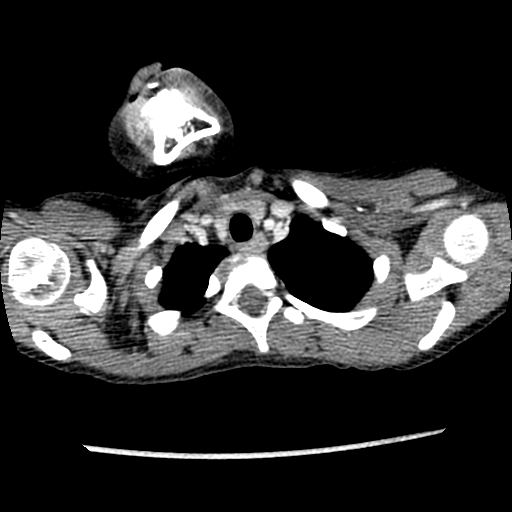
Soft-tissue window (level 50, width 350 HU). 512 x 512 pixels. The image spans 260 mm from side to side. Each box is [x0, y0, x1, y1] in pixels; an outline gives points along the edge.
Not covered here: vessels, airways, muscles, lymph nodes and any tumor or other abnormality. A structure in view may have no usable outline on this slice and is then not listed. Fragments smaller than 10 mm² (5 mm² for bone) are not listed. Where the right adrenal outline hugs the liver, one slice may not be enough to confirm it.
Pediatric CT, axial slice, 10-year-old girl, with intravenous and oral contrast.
Anatomy:
Vertebral canal at outline 246,286 256,286 264,293 266,297 266,304 262,311 247,312 240,307 237,297 240,291. Right lung: outline 185,244 196,244 202,247 220,246 225,251 225,254 209,274 207,286 202,296 203,302 197,308 186,313 180,309 169,309 160,301 164,289 164,271 177,248. The left lung is at outline 298,216 305,216 327,232 345,238 357,246 371,264 369,285 345,311 321,309 291,293 268,258 270,249 289,235 290,226. Esophagus at outline 259,231 263,232 267,236 269,241 265,250 257,253 242,253 237,251 239,245 246,243. Bone: outline 32,239 38,239 58,247 66,256 69,264 69,277 63,290 53,301 42,305 28,304 17,299 8,281 9,261 13,248 21,241; outline 39,330 47,334 56,343 64,347 68,351 68,355 63,359 58,359 49,355 41,349 32,337 33,334; outline 91,261 95,265 105,284 105,298 100,307 96,311 83,310 74,301 75,296 84,292 91,283 92,275 89,267 89,262; outline 172,203 175,205 175,211 171,220 154,239 147,243 142,243 141,240 143,232 150,220 161,209 168,204; [146, 267, 161, 287]; outline 163,91 177,94 191,106 214,118 219,126 215,133 190,142 168,163 158,163 154,158 154,122 148,108 148,101; outline 166,310 176,312 177,317 173,329 166,334 161,334 152,327 150,324 150,320 155,314; [207, 276, 219, 294]; outline 251,257 261,258 265,261 275,283 273,286 265,289 248,283 229,303 248,317 259,319 265,315 271,299 278,298 280,300 281,303 278,309 267,324 265,331 267,347 264,350 259,348 254,336 244,325 221,312 218,307 231,272 245,264; outline 289,297 296,298 314,308 325,312 356,312 371,309 373,311 373,315 360,327 354,329 343,329 321,319 308,316 304,316 300,322 296,323 291,321 285,315 286,310 292,306 288,298; outline 297,182 305,182 319,190 325,198 324,203 318,206 311,206 306,203 296,191 295,184; [324, 222, 345, 234]; [374, 256, 389, 280]; outline 437,258 463,271 465,273 465,278 461,281 449,283 419,299 413,299 410,296 406,286 407,276 425,273 431,267 434,260; outline 446,302 449,303 454,309 454,314 451,321 431,346 425,349 421,348 420,341 430,332 443,305; outline 463,216 472,216 479,220 487,233 487,243 483,252 475,259 465,263 450,255 444,241 444,236 448,227 455,220. Body surface (skin) at outline 150,64 191,72 221,99 233,125 233,141 223,163 227,171 253,167 337,171 399,159 422,159 440,164 497,193 510,210 511,282 510,300 506,307 488,326 449,352 407,370 364,371 330,366 248,367 164,384 121,385 60,371 29,357 18,346 1,302 1,213 15,204 32,204 72,191 137,194 148,189 147,183 127,172 113,157 108,145 108,128 128,83 141,68.